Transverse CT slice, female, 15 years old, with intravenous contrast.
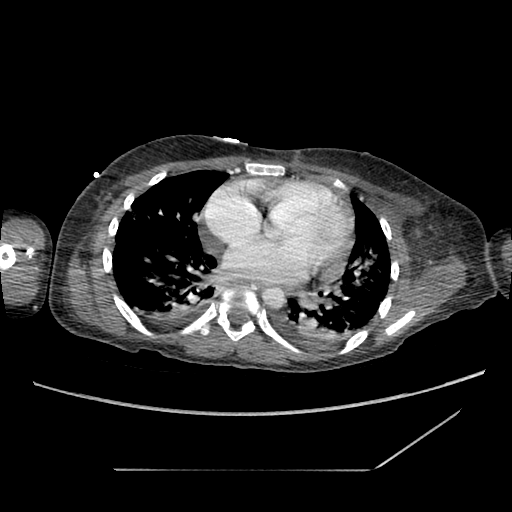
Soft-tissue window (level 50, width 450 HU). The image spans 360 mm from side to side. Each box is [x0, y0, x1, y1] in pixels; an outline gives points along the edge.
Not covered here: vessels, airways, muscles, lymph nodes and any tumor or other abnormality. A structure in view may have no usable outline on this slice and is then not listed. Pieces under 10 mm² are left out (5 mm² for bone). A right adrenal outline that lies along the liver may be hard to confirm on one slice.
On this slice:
Right lung: outline 194,170 218,170 228,175 193,217 201,245 216,264 206,273 196,271 198,279 184,290 183,298 172,301 165,310 146,311 130,306 118,290 112,268 120,220 134,200 149,188 167,177
Right breast: outline 178,135 199,135 209,137 213,142 213,147 200,153 146,167 133,169 120,166 119,164 125,157 135,149 162,138
Heart: outline 246,175 300,178 331,188 348,200 354,213 354,240 345,267 337,278 317,285 253,279 225,269 212,257 199,231 202,208 220,185
Spinal canal: [228, 309, 246, 323]
Esophagus: [257, 282, 267, 288]
Left breast: outline 321,149 347,149 377,156 404,170 411,179 411,185 406,189 393,187 324,165 315,159 316,151
Left lung: outline 352,197 362,202 379,223 389,253 389,283 375,313 365,324 337,331 322,324 317,317 322,314 322,308 329,310 333,306 334,296 342,295 342,277 345,272 351,270 353,275 358,277 370,264 368,260 360,258 350,260 356,240 356,217
Skeleton: [0, 244, 16, 269]; [102, 248, 111, 271]; [108, 218, 117, 235]; outline 114,296 116,296 125,303 135,314 140,323 150,335 134,327 123,316 115,304; [124, 194, 133, 209]; [149, 172, 165, 184]; outline 212,303 216,306 216,314 205,323 208,330 207,333 204,334 201,329 194,329 188,333 182,333 184,329 198,319; outline 226,290 233,291 228,302 230,306 226,312 226,317 229,322 228,328 232,332 240,332 242,330 242,326 249,321 254,326 252,331 236,340 233,340 227,334 223,327 218,323 218,318 220,315 219,307 220,304 224,301 223,293; outline 247,290 254,294 258,304 258,311 260,313 262,310 265,310 267,322 272,329 297,351 293,351 286,347 263,330 259,323 258,316 255,313 253,313 245,304 244,293; [246, 164, 283, 175]; [334, 180, 343, 187]; outline 361,331 365,331 367,333 365,338 352,349 341,353 345,348 348,340 352,336; [379, 297, 391, 317]; [380, 218, 391, 239]; outline 412,310 414,314 408,322 393,333 389,335 387,334 386,329 389,326; [391, 262, 399, 279]
Outer skin contour: outline 183,134 231,138 275,150 353,150 390,162 467,207 488,231 510,233 510,288 476,307 429,325 388,355 315,373 282,373 269,369 187,363 154,351 127,351 77,335 62,326 46,309 25,317 11,315 1,296 2,217 11,210 22,210 55,231 91,180 116,158 147,142